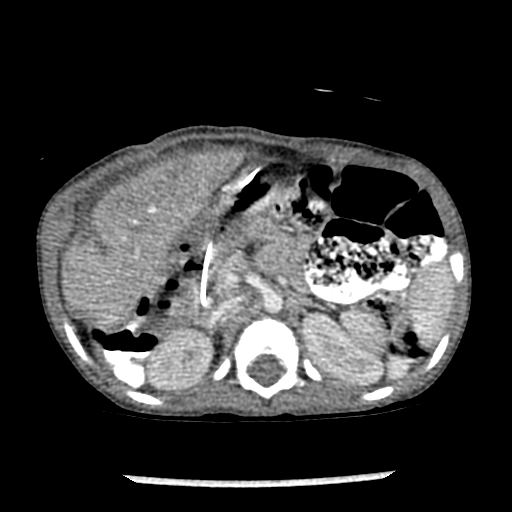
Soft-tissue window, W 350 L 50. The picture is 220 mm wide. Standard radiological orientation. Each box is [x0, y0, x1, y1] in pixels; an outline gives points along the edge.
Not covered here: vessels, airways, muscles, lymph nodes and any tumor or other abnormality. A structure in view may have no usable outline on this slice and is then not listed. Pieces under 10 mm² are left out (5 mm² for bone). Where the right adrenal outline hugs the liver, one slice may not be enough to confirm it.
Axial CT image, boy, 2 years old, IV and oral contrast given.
Anatomy:
[{"structure": "liver", "location": ["outline 234,149 242,152 243,160 219,184 175,239 157,274 125,320 119,325 105,327 77,317 64,298 61,264 66,250 95,205 113,188 140,172 196,153"], "area": "area 29.0 cm²"},
{"structure": "large bowel", "location": ["outline 144,295 148,295 151,301 142,328 156,333 159,340 145,358 143,385 140,388 131,388 111,373 105,357 92,343 89,329 92,326 109,331 122,328", "outline 307,160 359,161 388,166 413,176 432,196 446,229 447,260 428,264 417,271 409,283 407,295 408,319 422,345 431,352 424,361 389,354 388,332 375,312 360,306 327,303 309,289 303,274 303,254 314,233 296,223 275,221 268,213 270,205 289,185 298,167"], "area": "area 43.9 cm²"},
{"structure": "right kidney", "location": ["outline 181,329 196,329 203,332 213,345 213,358 204,376 195,384 182,389 158,389 148,380 147,360 170,333"], "area": "area 5.9 cm²"},
{"structure": "small bowel", "location": ["outline 214,197 215,212 203,238 195,284 195,307 200,312 209,313 207,326 176,326 161,334 147,323 153,304 152,287 174,245", "outline 262,213 266,214 275,224 295,225 311,234 310,241 300,255 301,276 309,291 308,294 299,293 280,273 265,275 244,251 230,242 234,228"], "area": "area 14.8 cm²"},
{"structure": "duodenum", "location": ["outline 214,223 228,228 229,233 219,250 215,268 209,283 209,308 203,310 198,304 199,277 206,240 210,228"], "area": "area 2.3 cm²"},
{"structure": "stomach", "location": ["outline 268,157 284,159 291,163 291,175 284,188 267,205 243,223 231,226 221,222 218,219 218,202 224,184 248,165"], "area": "area 6.0 cm²"},
{"structure": "pancreas", "location": ["outline 235,252 243,257 244,262 242,265 230,271 227,275 227,279 230,283 238,284 238,287 232,294 227,296 221,296 219,294 218,285 219,273 225,262"], "area": "area 1.2 cm²"},
{"structure": "vertebral canal", "location": ["[250, 357, 281, 383]"]},
{"structure": "left adrenal", "location": ["[285, 287, 328, 316]"]},
{"structure": "left kidney", "location": ["outline 311,312 320,312 331,318 346,330 359,347 379,358 383,367 383,374 379,380 366,385 340,383 319,369 306,349 301,332 302,320"], "area": "area 6.7 cm²"},
{"structure": "spleen", "location": ["[339, 310, 387, 355]", "[387, 357, 412, 380]", "outline 437,264 449,268 453,278 454,291 449,313 441,333 436,342 431,347 427,347 410,318 410,287 412,281 423,269"], "area": "area 8.6 cm²"},
{"structure": "bone", "location": ["outline 66,324 71,328 73,334 87,358 86,359 84,359 75,350 70,342 65,328", "[128, 391, 160, 404]", "[214, 359, 229, 379]", "outline 264,319 282,323 291,332 297,347 295,369 297,381 289,388 280,389 269,397 265,397 252,389 246,389 241,384 235,356 236,347 245,329 254,322 with a hole 262,352 274,353 283,360 282,362 288,369 275,384 268,388 259,385 245,372 245,367 249,362", "[304, 360, 320, 379]", "[364, 387, 392, 400]", "[428, 336, 447, 368]", "[450, 253, 463, 280]"]},
{"structure": "body surface (skin)", "location": ["outline 202,124 249,126 295,136 351,140 410,158 439,181 451,199 465,232 471,262 471,301 465,328 453,356 422,393 372,411 333,419 217,415 172,421 116,405 78,372 58,344 40,297 36,234 42,212 67,180 103,156 171,130"]}]